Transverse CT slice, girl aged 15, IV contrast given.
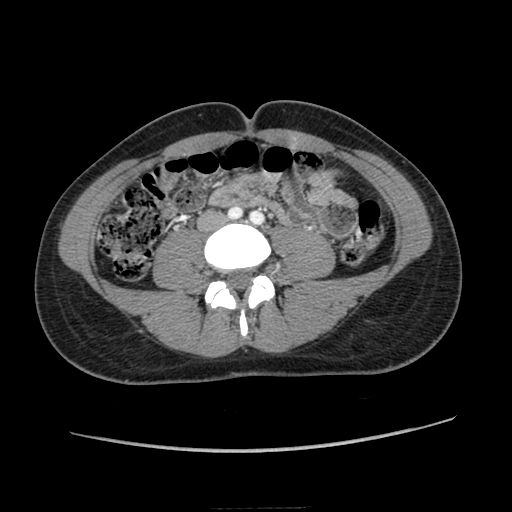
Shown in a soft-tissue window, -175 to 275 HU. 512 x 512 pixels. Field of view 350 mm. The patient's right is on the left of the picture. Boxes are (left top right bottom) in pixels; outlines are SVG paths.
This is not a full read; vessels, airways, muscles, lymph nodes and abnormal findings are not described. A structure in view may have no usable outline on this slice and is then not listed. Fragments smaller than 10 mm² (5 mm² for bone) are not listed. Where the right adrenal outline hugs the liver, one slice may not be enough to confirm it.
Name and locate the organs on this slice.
- Large bowel: outline M130 185H138L152 196L163 218L161 233L151 247L147 272L134 281L118 277L113 270V261L96 245V233L102 218L108 212H121L125 208L123 194Z; outline M367 198L376 200L381 207L382 236L378 245L360 262L356 264H349L342 260L340 253L344 244L356 232L357 208L358 205Z; area 27.9 cm²
- Small bowel: outline M238 139L313 152L323 157L326 168L340 169L344 176L335 186L357 202L355 229L345 237L335 239L326 235L316 223L286 225L264 204L250 207L205 205L169 219L163 214L158 200L140 180L143 173L161 162L203 151L219 152Z; area 60.2 cm²
- Bone: (204 223 270 269); (205 281 236 309); (239 310 247 336); (248 275 274 308)
- Body surface (skin): outline M277 100L309 102L351 118L398 151L434 187L453 224L461 260L459 302L442 337L411 363L367 375H256L193 383L132 385L95 377L67 361L46 336L34 295L42 233L64 191L119 142L164 114L206 102H221L252 112Z